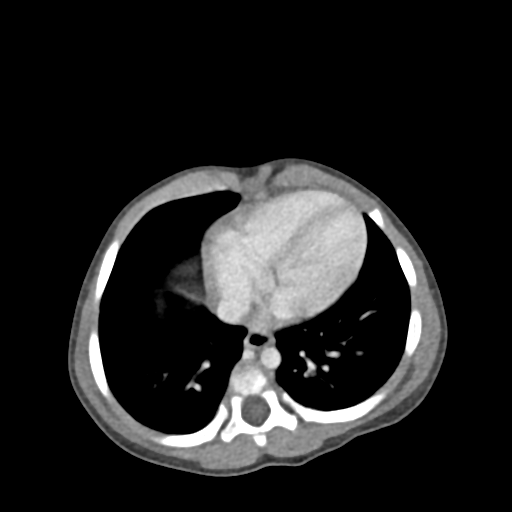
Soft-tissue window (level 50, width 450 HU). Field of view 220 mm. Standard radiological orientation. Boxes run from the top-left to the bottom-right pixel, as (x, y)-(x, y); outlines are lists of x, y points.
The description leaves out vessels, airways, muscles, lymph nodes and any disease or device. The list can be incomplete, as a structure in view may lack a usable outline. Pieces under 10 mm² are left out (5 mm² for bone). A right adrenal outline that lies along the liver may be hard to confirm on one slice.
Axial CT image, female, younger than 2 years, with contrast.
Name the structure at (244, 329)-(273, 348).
Esophagus.
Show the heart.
Outline (304, 189) (339, 194) (360, 211) (366, 231) (366, 248) (356, 277) (329, 304) (291, 323) (263, 328) (222, 320) (215, 313) (207, 291) (202, 257) (207, 231) (226, 214) (254, 199) (280, 191).
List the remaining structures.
- Right lung: outline (216, 192) (229, 192) (237, 197) (237, 201) (208, 222) (195, 241) (178, 250) (163, 264) (144, 290) (141, 306) (146, 322) (159, 337) (166, 335) (182, 318) (191, 316) (207, 315) (224, 326) (241, 328) (244, 330) (241, 352) (229, 369) (225, 388) (210, 419) (193, 431) (164, 431) (137, 419) (119, 401) (108, 382) (100, 346) (102, 297) (120, 249) (149, 212) (169, 202) with a hole (205, 357) (212, 360) (212, 366) (200, 377) (203, 391) (201, 394) (191, 392) (186, 397) (181, 393) (181, 387) with a hole (162, 368) (169, 368) (170, 375) (164, 384) (151, 390) (151, 383) (159, 376) (146, 377) (144, 374)
- Spinal canal: (242, 394)-(268, 424)
- Left lung: outline (367, 219) (391, 245) (407, 285) (409, 315) (405, 342) (393, 370) (366, 397) (345, 407) (325, 409) (295, 399) (278, 380) (284, 355) (278, 346) (277, 335) (299, 326) (306, 334) (308, 328) (305, 325) (331, 310) (358, 281) (368, 250) with a hole (369, 307) (379, 311) (357, 322) (357, 317) with a hole (352, 334) (354, 337) (348, 344) (364, 349) (367, 353) (363, 357) (354, 358) (346, 354) (332, 360) (323, 355) (324, 347) (333, 349) (338, 339) with a hole (299, 349) (305, 349) (309, 355) (330, 364) (326, 377) (336, 387) (335, 394) (328, 395) (329, 389) (318, 380) (306, 381) (301, 377) (303, 362) (297, 355)
- Bones: outline (93, 333) (95, 333) (97, 337) (103, 374) (107, 387) (107, 395) (105, 395) (101, 391) (96, 383) (90, 365) (89, 341); outline (115, 241) (117, 241) (118, 243) (115, 258) (101, 294) (96, 299) (96, 284) (100, 268) (106, 252); outline (222, 404) (227, 414) (215, 435) (211, 439) (192, 446) (173, 446) (167, 445) (160, 441) (161, 439) (168, 436) (193, 434) (202, 430) (216, 417); outline (268, 390) (275, 393) (277, 401) (283, 410) (295, 417) (295, 428) (291, 430) (280, 425) (273, 426) (262, 433) (265, 436) (265, 443) (263, 445) (258, 445) (252, 434) (242, 432) (236, 434) (229, 441) (224, 441) (221, 434) (232, 418) (232, 398) (234, 396) (241, 398) (241, 418) (251, 426) (258, 428) (265, 422) (271, 412) (269, 404) (262, 395); (233, 370)-(265, 394); outline (284, 394) (286, 394) (296, 404) (306, 409) (320, 412) (343, 410) (361, 404) (379, 394) (382, 394) (383, 396) (368, 411) (355, 419) (324, 423) (316, 421) (307, 421) (304, 419) (294, 407) (284, 399); (369, 209)-(383, 227); (397, 248)-(416, 286); (406, 310)-(421, 354)
- Skin surface: outline (284, 158) (317, 162) (362, 184) (395, 215) (423, 253) (439, 289) (447, 328) (445, 351) (433, 384) (419, 404) (402, 419) (295, 465) (267, 467) (239, 475) (202, 475) (159, 465) (129, 453) (115, 443) (84, 408) (68, 367) (70, 332) (78, 298) (106, 233) (135, 198) (169, 176) (200, 166) (244, 167)